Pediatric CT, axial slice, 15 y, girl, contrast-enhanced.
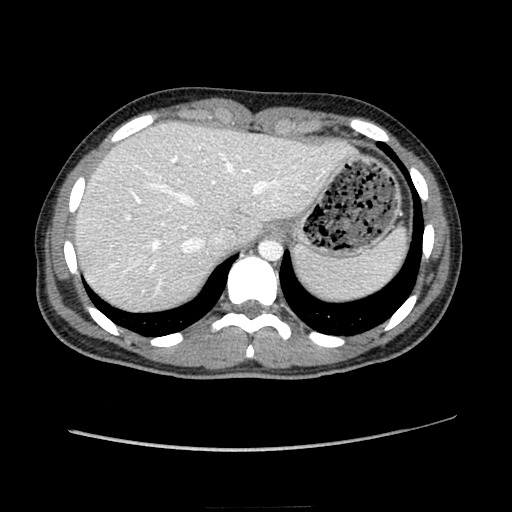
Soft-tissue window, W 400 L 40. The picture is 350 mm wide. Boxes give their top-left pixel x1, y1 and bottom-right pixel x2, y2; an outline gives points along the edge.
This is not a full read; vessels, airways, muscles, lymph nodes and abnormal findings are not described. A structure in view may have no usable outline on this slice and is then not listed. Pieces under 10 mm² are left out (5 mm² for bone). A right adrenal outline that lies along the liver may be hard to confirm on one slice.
On this slice:
The spinal canal is at x1=242 y1=299 x2=260 y2=317. Right lung at outline [229, 259, 232, 261, 227, 270, 225, 284, 215, 302, 200, 317, 188, 325, 168, 333, 162, 333, 160, 330, 160, 334, 146, 335, 121, 325, 101, 311, 90, 295, 93, 293, 111, 308, 127, 314, 157, 314, 175, 310, 195, 300, 204, 289, 212, 273]. Left lung: outline [415, 198, 418, 200, 423, 222, 421, 254, 414, 274, 415, 280, 403, 302, 381, 322, 355, 333, 326, 333, 309, 325, 290, 306, 284, 294, 280, 269, 285, 256, 289, 258, 297, 283, 316, 300, 340, 306, 365, 300, 383, 290, 406, 263, 414, 241]; x1=382 y1=146 x2=397 y2=161. The esophagus is at x1=261 y1=220 x2=291 y2=236. Liver: outline [170, 121, 308, 144, 343, 141, 358, 152, 345, 157, 336, 166, 302, 212, 265, 221, 250, 241, 219, 257, 192, 297, 156, 311, 126, 310, 103, 299, 83, 274, 76, 247, 78, 211, 92, 173, 108, 152, 134, 134]. The spleen is at outline [401, 225, 406, 229, 403, 257, 391, 277, 377, 289, 353, 299, 329, 301, 316, 297, 302, 283, 294, 264, 294, 245, 305, 246, 327, 257, 354, 257, 378, 244]. The stomach is at outline [356, 155, 374, 158, 391, 171, 399, 187, 399, 209, 387, 232, 363, 251, 352, 255, 321, 253, 296, 240, 292, 234, 293, 226, 314, 203, 339, 165]. Bones at x1=63 y1=241 x2=76 y2=272; x1=69 y1=178 x2=84 y2=211; outline [90, 308, 96, 309, 110, 320, 116, 327, 117, 334, 116, 335, 110, 333, 99, 325, 90, 314]; outline [148, 115, 152, 118, 151, 123, 124, 138, 115, 141, 112, 140, 113, 135, 122, 126, 136, 118]; x1=151 y1=333 x2=182 y2=347; outline [229, 313, 242, 314, 250, 320, 263, 313, 270, 313, 276, 316, 288, 326, 290, 334, 286, 339, 284, 339, 280, 335, 278, 330, 273, 326, 264, 326, 255, 331, 249, 332, 242, 329, 239, 326, 234, 325, 223, 326, 219, 329, 216, 329, 212, 325]; x1=228 y1=256 x2=276 y2=305; x1=246 y1=345 x2=253 y2=357; x1=309 y1=332 x2=343 y2=347; outline [353, 120, 366, 122, 378, 127, 386, 134, 387, 139, 374, 139, 356, 130, 351, 125]; outline [412, 296, 415, 296, 415, 302, 409, 313, 399, 323, 387, 330, 385, 328, 392, 316]; outline [412, 168, 417, 170, 425, 180, 428, 190, 426, 199, 423, 199, 420, 196, 414, 185, 410, 174]; x1=423 y1=225 x2=434 y2=257. Skin surface at outline [186, 86, 348, 96, 383, 110, 424, 145, 441, 169, 455, 202, 461, 229, 461, 263, 447, 308, 423, 339, 391, 359, 308, 379, 188, 379, 94, 359, 72, 349, 53, 333, 38, 305, 34, 236, 40, 210, 54, 180, 76, 147, 115, 111, 147, 94].